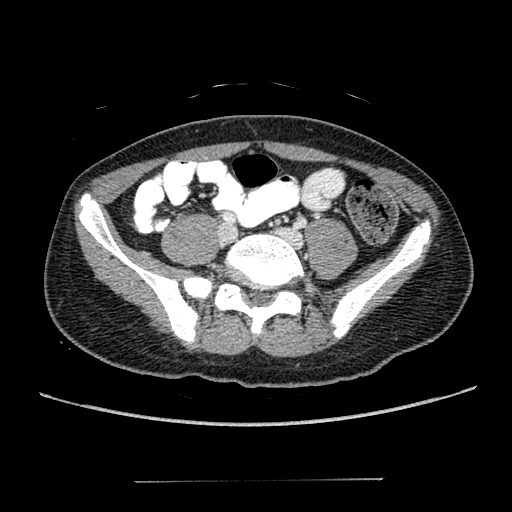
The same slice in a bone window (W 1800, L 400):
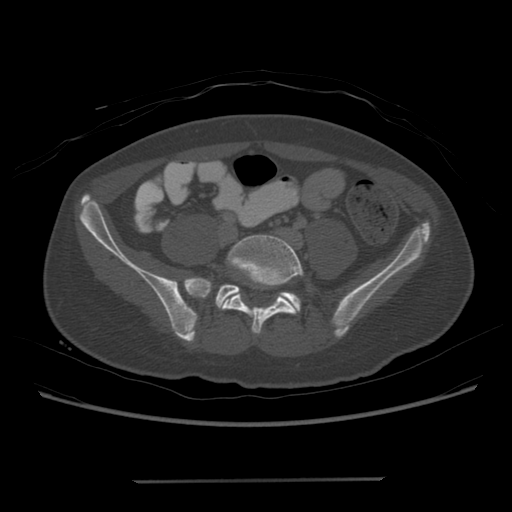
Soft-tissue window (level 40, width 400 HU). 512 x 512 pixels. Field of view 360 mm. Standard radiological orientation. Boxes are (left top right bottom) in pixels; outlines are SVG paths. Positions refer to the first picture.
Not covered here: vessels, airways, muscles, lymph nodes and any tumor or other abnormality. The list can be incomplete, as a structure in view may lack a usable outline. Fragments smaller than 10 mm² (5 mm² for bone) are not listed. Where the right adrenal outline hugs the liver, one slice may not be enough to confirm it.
Axial CT image, boy aged 15, IV and oral contrast given.
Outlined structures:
Small intestine: outline M171 160H219L226 165L232 179L246 190L272 184L285 174L303 182L310 174L328 167L341 170L346 177L343 191L327 209L312 211L298 204L247 228L233 211L214 209L211 198L216 195L217 186L201 183L194 176L188 198L183 203L173 205L165 197L159 205L157 216L169 218V224L159 233H139L132 222L136 190Z
Large intestine: (229 151 281 187); outline M359 179L378 182L391 193L399 207V218L393 236L386 244L379 247L370 245L364 240L346 209L348 192L351 186Z
Bones: outline M85 194H88L99 206L113 240L132 263L153 274L174 279L177 282L183 300L197 315L193 327L194 338L190 342L175 334L167 312L151 286L134 269L106 249L83 225L79 215L83 207L80 200Z; (184 277 211 298); outline M224 284L236 285L240 289L239 293L242 300L250 309L254 306L266 307L272 304L276 299L275 297L283 291L291 292L299 298L300 309L294 314L284 312L275 313L264 321L261 331L258 334L254 333L251 329V323L253 320L252 316L236 309L223 310L215 304V297L219 287Z; outline M259 234L284 239L294 249L303 273L293 276L284 283L265 286L257 284L248 275H245L243 270L227 262L228 253L237 242L245 237Z; outline M426 221L430 227L429 237L422 245L419 257L389 277L348 323L349 327L347 330L338 337L334 333L337 326L332 319L340 300L347 293L373 277L388 265L402 249L411 233Z
Skin surface: outline M242 114L302 116L343 126L397 152L440 187L459 220L473 264L472 286L467 300L440 336L398 356L371 375L330 385L297 388L246 387L194 376L164 379L139 375L99 361L63 336L46 306L44 266L60 207L74 180L96 162L156 132L187 122Z